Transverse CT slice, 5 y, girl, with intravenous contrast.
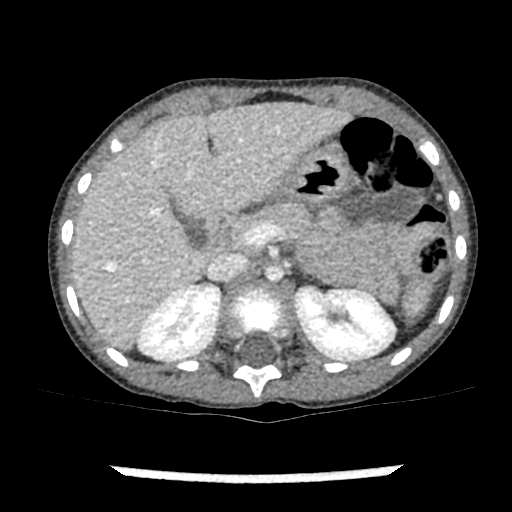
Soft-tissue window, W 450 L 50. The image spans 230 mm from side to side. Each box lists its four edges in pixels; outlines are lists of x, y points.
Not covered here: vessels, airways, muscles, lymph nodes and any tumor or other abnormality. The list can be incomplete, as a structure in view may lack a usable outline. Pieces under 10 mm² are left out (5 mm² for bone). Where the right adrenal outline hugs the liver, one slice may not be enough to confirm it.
Structures:
| Label | Position |
|---|---|
| Liver | outline (272, 102) (320, 106) (346, 111) (352, 116) (333, 133) (312, 142) (273, 189) (255, 203) (235, 210) (215, 210) (205, 216) (189, 216) (180, 210) (175, 197) (169, 197) (169, 209) (189, 247) (198, 252) (209, 242) (223, 251) (210, 259) (200, 277) (169, 293) (145, 314) (136, 330) (135, 343) (129, 350) (115, 347) (90, 321) (72, 276) (74, 233) (91, 186) (101, 172) (151, 126) (227, 108) |
| Right kidney | outline (206, 283) (215, 284) (220, 291) (217, 325) (210, 343) (201, 352) (176, 361) (162, 361) (145, 355) (137, 340) (139, 330) (150, 312) (181, 288) |
| Gallbladder | outline (171, 198) (176, 200) (177, 209) (181, 214) (191, 218) (202, 218) (204, 220) (203, 226) (207, 238) (205, 244) (200, 249) (194, 249) (190, 245) (182, 226) (170, 207) (169, 200) |
| Duodenum | left=206, top=211, right=233, bottom=243 |
| Pancreas | outline (276, 203) (296, 203) (307, 208) (312, 216) (312, 223) (309, 230) (302, 235) (293, 237) (276, 221) (262, 221) (246, 229) (242, 234) (245, 241) (259, 252) (258, 257) (250, 259) (243, 252) (230, 252) (228, 250) (229, 236) (235, 222) (241, 217) (251, 215) (262, 206) |
| Spinal canal | left=240, top=333, right=276, bottom=369 |
| Stomach | outline (324, 143) (340, 150) (349, 163) (352, 182) (345, 194) (316, 208) (295, 201) (267, 201) (298, 159) (310, 148) |
| Small intestine | outline (397, 184) (424, 191) (417, 209) (403, 220) (402, 226) (408, 229) (428, 224) (433, 230) (415, 245) (415, 275) (405, 284) (399, 305) (386, 305) (360, 287) (333, 286) (316, 281) (302, 272) (291, 251) (283, 251) (284, 242) (298, 239) (312, 229) (315, 210) (340, 200) (352, 186) (375, 196) (392, 191) |
| Left kidney | outline (303, 286) (323, 291) (354, 288) (367, 292) (392, 320) (396, 331) (394, 339) (383, 351) (365, 359) (344, 361) (323, 355) (308, 340) (296, 314) (294, 297) |
| Large intestine | outline (359, 114) (386, 120) (412, 142) (433, 171) (433, 181) (429, 187) (419, 189) (397, 182) (389, 191) (374, 194) (356, 185) (352, 164) (340, 144) (339, 133); outline (423, 201) (437, 206) (447, 214) (452, 257) (448, 266) (435, 280) (428, 276) (419, 277) (416, 272) (416, 248) (423, 239) (435, 233) (433, 226) (427, 221) (409, 227) (404, 226) (405, 221) (419, 210) |
| Spleen | left=402, top=278, right=432, bottom=326 |
| Skeleton | left=61, top=220, right=73, bottom=244; left=66, top=286, right=79, bottom=315; left=78, top=173, right=91, bottom=193; left=107, top=348, right=127, bottom=366; left=111, top=139, right=122, bottom=152; left=177, top=360, right=198, bottom=371; left=233, top=297, right=279, bottom=331; outline (244, 365) (249, 366) (253, 369) (260, 369) (264, 366) (272, 365) (278, 370) (280, 376) (278, 378) (272, 378) (267, 380) (263, 385) (260, 394) (256, 396) (248, 382) (244, 379) (237, 378) (234, 376) (238, 368); left=325, top=363, right=346, bottom=372; left=391, top=348, right=411, bottom=365; left=419, top=141, right=439, bottom=164; left=438, top=296, right=453, bottom=323; left=448, top=190, right=459, bottom=210; left=455, top=236, right=466, bottom=259 |
| Outer skin contour | outline (317, 77) (358, 78) (396, 94) (434, 129) (459, 167) (475, 210) (477, 257) (471, 288) (454, 327) (438, 348) (397, 384) (373, 398) (348, 405) (303, 408) (270, 404) (218, 409) (153, 399) (121, 387) (93, 365) (73, 342) (60, 318) (52, 292) (48, 233) (57, 196) (69, 172) (119, 115) (144, 97) (171, 84) (200, 78) |